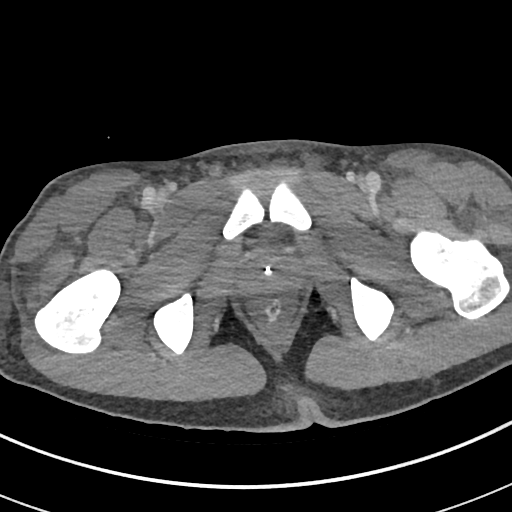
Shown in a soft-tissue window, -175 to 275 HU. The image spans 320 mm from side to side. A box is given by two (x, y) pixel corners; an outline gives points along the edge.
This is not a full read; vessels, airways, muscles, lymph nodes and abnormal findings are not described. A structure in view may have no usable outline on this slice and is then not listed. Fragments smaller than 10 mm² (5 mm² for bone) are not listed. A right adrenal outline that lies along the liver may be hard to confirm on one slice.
Pediatric CT, axial slice, 16 y, boy, contrast given.
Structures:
Urinary bladder: outline (263, 222) (272, 223) (277, 227) (279, 232) (274, 239) (270, 240) (258, 235) (258, 226); 1.3 cm²
Rectum: outline (266, 294) (292, 294) (296, 298) (297, 305) (293, 321) (289, 328) (278, 337) (269, 337) (262, 333) (252, 322) (246, 308) (246, 302) (250, 297); 6.9 cm²
Prostate: outline (263, 250) (280, 252) (288, 258) (294, 274) (294, 282) (291, 286) (281, 291) (262, 293) (251, 293) (246, 289) (242, 280) (242, 267) (251, 256); 7.4 cm²
Right proximal femur: outline (98, 270) (110, 272) (119, 284) (119, 296) (98, 329) (99, 344) (89, 352) (67, 352) (58, 349) (37, 331) (37, 313) (66, 287); 17.9 cm²
Left proximal femur: outline (421, 232) (435, 232) (452, 242) (476, 241) (483, 244) (487, 252) (502, 266) (509, 287) (506, 294) (494, 307) (481, 315) (466, 317) (459, 314) (454, 308) (449, 288) (426, 277) (414, 265) (410, 247); 20.4 cm²
Other bones: outline (186, 293) (189, 294) (192, 301) (192, 333) (184, 350) (180, 354) (177, 354) (162, 341) (156, 331) (153, 320) (156, 312) (160, 308) (174, 302); outline (245, 189) (250, 190) (257, 198) (257, 200) (263, 208) (263, 217) (261, 221) (251, 224) (231, 239) (227, 239) (223, 234) (223, 229) (238, 202) (239, 197); outline (282, 182) (298, 199) (307, 212) (311, 220) (311, 224) (307, 229) (300, 230) (288, 223) (271, 220) (270, 200) (272, 198) (274, 190); outline (352, 278) (355, 278) (369, 288) (383, 293) (393, 306) (393, 312) (389, 323) (374, 340) (370, 340) (366, 336) (356, 321) (351, 296)
Skin surface: outline (286, 139) (350, 146) (404, 142) (447, 144) (477, 152) (510, 173) (510, 368) (393, 417) (348, 427) (313, 426) (274, 434) (184, 429) (113, 417) (1, 377) (1, 243) (48, 183) (66, 172) (93, 164) (168, 160) (228, 144)